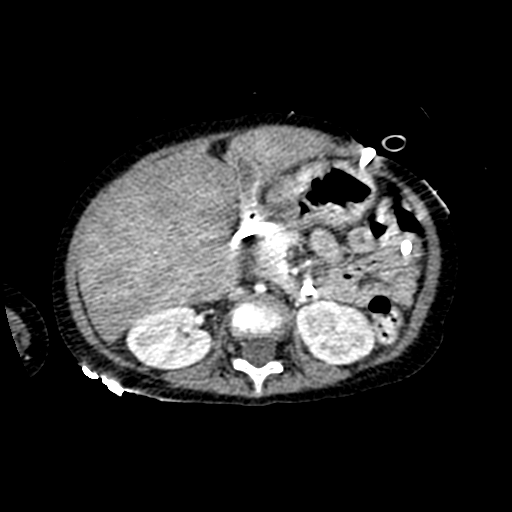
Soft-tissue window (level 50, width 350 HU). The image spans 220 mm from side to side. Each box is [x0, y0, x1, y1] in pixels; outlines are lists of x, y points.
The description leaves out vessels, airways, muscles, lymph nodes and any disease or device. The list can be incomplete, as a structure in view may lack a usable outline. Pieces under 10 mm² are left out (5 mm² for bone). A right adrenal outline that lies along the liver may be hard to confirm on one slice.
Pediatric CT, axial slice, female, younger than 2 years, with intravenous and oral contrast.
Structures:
- Liver: outline 268,128 313,134 346,148 348,152 323,153 302,160 264,183 259,163 237,151 231,158 236,218 227,242 229,251 240,259 234,287 206,303 164,305 143,311 132,319 116,340 105,343 88,317 77,278 80,235 99,199 119,180 152,162 203,142 209,143 205,152 208,156 220,158 226,153 232,137
- Right kidney: outline 182,306 192,308 196,313 197,326 210,334 212,340 209,351 195,363 176,369 159,369 142,363 126,344 126,336 132,324 150,312
- Duodenum: outline 260,204 263,205 268,215 279,224 279,227 272,232 248,235 243,239 241,250 238,252 232,251 230,249 229,244 232,236 239,225 242,214 246,210; outline 296,274 308,274 315,280 317,284 317,294 304,303 298,303 294,301 290,297 287,290 288,280 293,275
- Gallbladder: outline 238,154 241,154 251,159 257,165 261,172 261,181 255,203 243,208 240,207 233,163 234,157
- Vertebral canal: outline 255,336 267,338 271,340 275,345 273,357 271,360 263,365 254,365 250,363 242,354 243,344 249,338
- Pancreas: outline 283,230 297,230 304,236 301,243 290,245 287,249 286,255 275,263 275,266 280,273 288,275 285,282 285,289 262,276 256,270 251,261 251,248 256,238
- Stomach: outline 323,158 351,160 368,169 378,190 373,209 359,223 343,232 333,231 322,224 295,228 271,216 265,203 268,189 288,172
- Left kidney: outline 317,301 330,301 351,306 366,318 374,338 374,347 366,357 350,363 334,364 312,354 296,324 296,313 301,307
- Small bowel: outline 360,225 367,227 373,243 381,250 394,249 406,239 421,237 424,264 415,302 409,310 403,310 389,294 379,291 348,303 319,297 319,265 308,245 309,232 314,228 324,228 336,237 341,246 346,246 346,233
- Large bowel: outline 372,294 383,294 391,298 405,320 400,334 390,345 384,346 377,342 370,320 355,304 358,300; outline 385,194 396,196 408,204 419,218 422,226 422,232 417,237 404,238 397,246 392,248 379,247 374,241 366,223 366,220 375,210 379,200
- Bone: outline 243,304 252,304 257,308 264,307 264,311 267,316 275,314 280,319 277,319 275,321 278,323 271,327 268,331 258,329 254,332 251,331 249,328 247,328 244,331 241,330 237,326 233,325 233,317 234,311; outline 237,359 245,360 255,368 261,368 269,362 274,361 278,362 281,365 282,370 279,372 271,372 266,375 260,384 259,391 257,391 256,384 250,375 245,371 236,369 234,367 233,362
- Body surface (skin): outline 263,111 294,112 332,122 403,165 440,197 453,229 458,268 441,341 431,358 408,377 368,391 332,399 258,406 170,402 119,392 90,376 60,347 53,348 39,363 29,363 14,338 4,305 5,298 13,293 40,303 48,298 63,225 92,179 130,147 166,130